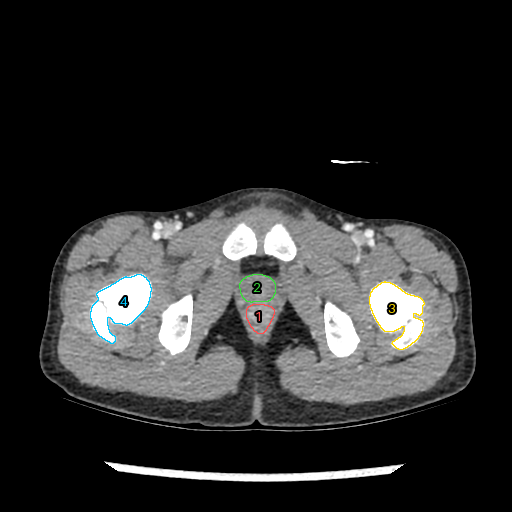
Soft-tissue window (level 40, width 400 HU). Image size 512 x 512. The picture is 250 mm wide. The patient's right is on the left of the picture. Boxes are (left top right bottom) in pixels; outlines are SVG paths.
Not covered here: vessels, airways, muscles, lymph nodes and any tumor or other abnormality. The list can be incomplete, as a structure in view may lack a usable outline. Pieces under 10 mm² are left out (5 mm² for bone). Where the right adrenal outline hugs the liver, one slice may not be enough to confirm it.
Axial CT, boy aged 6, contrast-enhanced.
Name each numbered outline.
1: rectum
2: prostate
3: left proximal femur
4: right proximal femur
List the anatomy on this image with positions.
Rectum at (246 304 274 333). Prostate: (239 274 275 302). Right proximal femur: outline M136 274L143 275L149 281L151 291L148 304L127 325L114 323L109 317L107 318L109 331L115 336V341L110 343L97 334L90 318L91 307L98 299L96 293L125 276L130 277Z. Left proximal femur at (369 281 424 349). Other bones at (159 296 192 353); (223 224 257 259); (264 224 295 260); (324 303 358 357). Outer skin contour at outline M247 188L287 190L353 215L422 224L448 238L463 259L471 293L475 362L466 385L455 394L429 405L349 425L316 429L247 427L215 430L119 415L72 397L49 379L42 368L40 346L50 281L60 251L77 230L109 214L176 209Z.